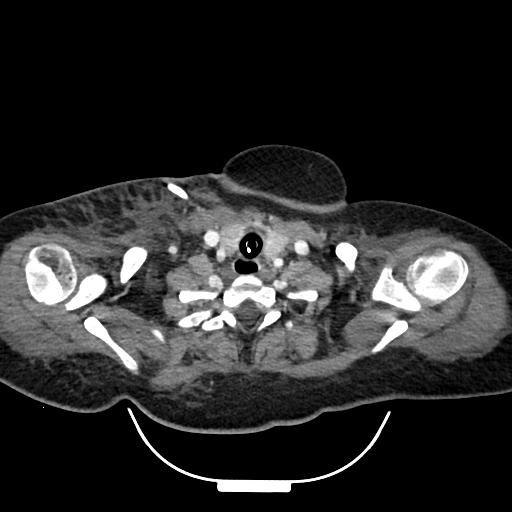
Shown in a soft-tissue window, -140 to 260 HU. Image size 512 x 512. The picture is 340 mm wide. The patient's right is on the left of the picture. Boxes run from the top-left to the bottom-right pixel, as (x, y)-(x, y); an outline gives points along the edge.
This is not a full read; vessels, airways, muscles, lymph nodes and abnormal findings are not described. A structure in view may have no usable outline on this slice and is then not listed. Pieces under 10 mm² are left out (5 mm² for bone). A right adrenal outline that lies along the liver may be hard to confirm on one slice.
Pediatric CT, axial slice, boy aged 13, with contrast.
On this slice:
[{"structure": "esophagus", "location": ["(232, 256)-(261, 275)"]},
{"structure": "spinal canal", "location": ["(239, 305)-(260, 325)"]},
{"structure": "bones", "location": ["(26, 242)-(76, 304)", "outline (92, 275) (97, 275) (103, 278) (105, 281) (105, 286) (103, 290) (96, 297) (87, 303) (73, 309) (67, 309) (65, 305) (78, 292) (81, 282) (86, 277)", "outline (89, 317) (94, 317) (105, 328) (110, 338) (132, 358) (135, 362) (134, 369) (126, 366) (119, 355) (106, 342) (86, 329) (84, 326) (84, 321)", "(120, 247)-(146, 282)", "(179, 290)-(216, 302)", "outline (203, 311) (209, 311) (209, 315) (197, 324) (193, 324) (188, 327) (184, 327) (179, 324) (179, 322) (183, 318) (196, 312)", "outline (224, 310) (227, 310) (235, 318) (234, 325) (232, 326) (225, 320) (223, 320) (222, 326) (216, 329) (207, 330) (202, 327) (204, 322) (218, 316)", "(223, 276)-(275, 307)", "(259, 311)-(279, 328)", "(288, 290)-(317, 301)", "(336, 242)-(357, 270)", "outline (385, 268) (389, 268) (391, 270) (391, 277) (395, 281) (401, 283) (405, 289) (418, 301) (420, 305) (419, 309) (409, 310) (402, 307) (398, 307) (383, 300) (373, 298) (373, 290) (380, 278) (382, 271)", "outline (396, 320) (402, 320) (406, 322) (407, 328) (402, 333) (390, 340) (383, 347) (374, 351) (374, 348) (381, 341) (388, 329)", "(410, 252)-(467, 300)"]},
{"structure": "skin surface", "location": ["outline (268, 144) (297, 146) (327, 156) (341, 171) (353, 198) (391, 200) (431, 208) (474, 224) (510, 244) (510, 392) (455, 399) (399, 399) (330, 411) (302, 423) (261, 431) (197, 433) (159, 423) (125, 403) (96, 412) (71, 411) (43, 403) (1, 383) (1, 216) (117, 182) (211, 172) (246, 149)"]}]